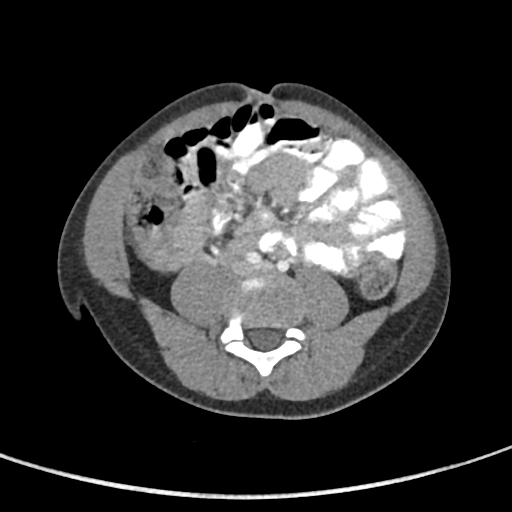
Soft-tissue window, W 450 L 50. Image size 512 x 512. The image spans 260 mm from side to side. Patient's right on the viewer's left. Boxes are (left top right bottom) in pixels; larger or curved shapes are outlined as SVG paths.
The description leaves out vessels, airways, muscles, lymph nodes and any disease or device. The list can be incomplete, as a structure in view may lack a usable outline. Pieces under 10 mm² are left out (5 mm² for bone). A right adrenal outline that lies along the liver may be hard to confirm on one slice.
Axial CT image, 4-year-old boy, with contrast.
Structures:
- Small intestine: outline M257 99L273 102L283 115L301 116L314 122L333 138L348 136L378 159L403 204L406 241L398 259L369 250L350 275L342 277L288 255L264 253L258 249L248 251L227 264L211 263L199 256L205 252L214 257L223 245V240L212 232L211 199L196 189L182 193L170 179L166 156L158 148L171 136L207 124Z
- Large intestine: outline M153 151L165 158L167 176L181 195L197 191L204 194L211 205L207 241L186 268L171 275L156 273L139 259L124 222L126 198L134 171L141 159Z; (352 252 398 300)
- Skeleton: outline M236 316L241 317L239 324L243 337L240 341L249 349L260 352H268L277 349L287 340L297 342L300 345V348L278 360L273 365L270 372L263 376L251 362L228 351L225 348L227 344L221 340V336L229 326L230 320Z; (243 279 262 288); (286 328 304 340)
- Outer skin contour: outline M224 82L257 89L300 83L342 101L366 120L411 166L427 188L443 221L449 244L450 286L445 315L437 334L419 360L399 378L339 411L306 419H268L225 415L186 403L132 370L95 327L66 302L60 291L57 258L62 231L80 192L98 166L127 135L170 102L198 88Z